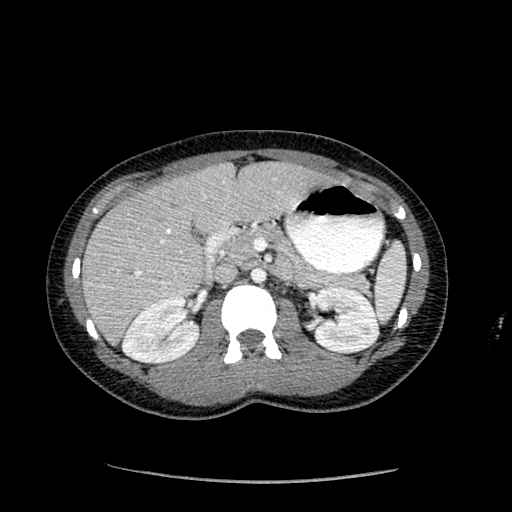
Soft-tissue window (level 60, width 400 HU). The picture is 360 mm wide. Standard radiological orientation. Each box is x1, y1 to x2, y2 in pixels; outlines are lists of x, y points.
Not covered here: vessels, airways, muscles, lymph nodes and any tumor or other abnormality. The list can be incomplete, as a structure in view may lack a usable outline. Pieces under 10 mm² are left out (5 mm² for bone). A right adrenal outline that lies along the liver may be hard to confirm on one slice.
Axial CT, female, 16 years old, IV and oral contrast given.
On this slice:
| Structure | Location |
|---|---|
| Liver | outline [225, 162, 230, 162, 236, 173, 242, 166, 257, 162, 292, 163, 333, 180, 310, 189, 276, 217, 240, 221, 212, 233, 195, 229, 194, 235, 203, 253, 203, 270, 197, 289, 190, 294, 165, 296, 148, 302, 131, 318, 119, 342, 110, 344, 94, 323, 82, 290, 84, 253, 94, 229, 108, 211, 127, 198] |
| Right kidney | outline [169, 297, 185, 299, 183, 315, 197, 324, 199, 328, 197, 341, 184, 354, 169, 361, 145, 363, 132, 359, 122, 349, 122, 341, 129, 326, 146, 307] |
| Duodenum | outline [236, 224, 242, 224, 244, 227, 241, 231, 233, 235, 219, 248, 214, 266, 212, 286, 210, 288, 204, 287, 204, 246, 206, 240, 211, 235]; outline [277, 253, 284, 256, 289, 261, 291, 266, 291, 278, 287, 283, 280, 281, 263, 267, 255, 267, 246, 271, 240, 269, 240, 267, 245, 262, 253, 258, 258, 258, 271, 264, 274, 262] |
| Pancreas | outline [257, 227, 272, 227, 281, 231, 298, 257, 315, 270, 339, 276, 364, 274, 368, 281, 370, 295, 368, 296, 355, 287, 342, 284, 316, 288, 305, 287, 299, 284, 294, 277, 289, 257, 284, 252, 273, 248, 269, 241, 260, 235, 253, 238, 251, 253, 248, 257, 240, 263, 232, 262, 226, 254, 226, 246, 229, 241, 237, 234] |
| Spinal canal | x1=237 y1=330 x2=263 y2=346 |
| Stomach | outline [334, 184, 347, 186, 372, 202, 385, 224, 384, 240, 377, 257, 363, 269, 347, 274, 332, 273, 309, 264, 297, 251, 284, 227, 286, 214, 296, 203, 311, 192] |
| Left kidney | outline [336, 286, 358, 291, 369, 301, 375, 313, 378, 325, 377, 338, 371, 345, 358, 351, 333, 351, 322, 347, 315, 339, 314, 333, 319, 325, 335, 320, 335, 313, 332, 310, 321, 310, 317, 307, 316, 296, 323, 288] |
| Spleen | x1=374 y1=239 x2=406 y2=323 |
| Skeleton | x1=72 y1=258 x2=80 y2=278; x1=86 y1=319 x2=98 y2=338; outline [236, 286, 256, 286, 265, 290, 271, 297, 277, 317, 271, 334, 281, 353, 278, 359, 272, 359, 266, 354, 266, 349, 262, 343, 264, 334, 257, 329, 248, 328, 236, 336, 241, 348, 240, 359, 234, 363, 224, 361, 230, 335, 222, 324, 222, 305, 227, 293]; x1=395 y1=207 x2=405 y2=218; x1=397 y1=308 x2=407 y2=327; x1=413 y1=253 x2=421 y2=270 |
| Outer skin contour | outline [224, 130, 291, 130, 339, 140, 394, 172, 419, 197, 432, 216, 441, 235, 447, 261, 447, 303, 443, 324, 424, 359, 401, 382, 374, 401, 352, 409, 325, 413, 254, 403, 210, 419, 173, 419, 136, 409, 115, 398, 82, 373, 61, 348, 48, 311, 46, 270, 54, 236, 69, 208, 88, 186, 116, 164, 169, 142] |